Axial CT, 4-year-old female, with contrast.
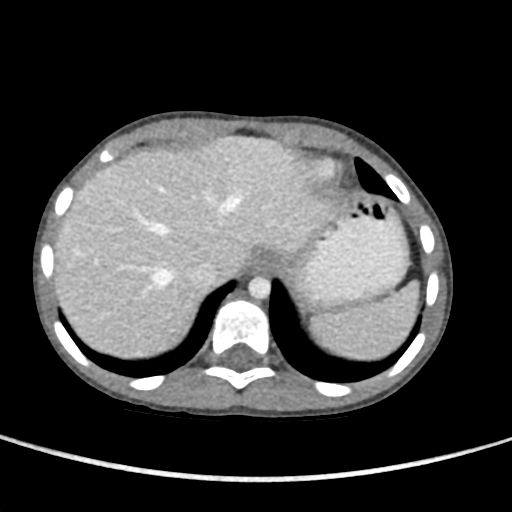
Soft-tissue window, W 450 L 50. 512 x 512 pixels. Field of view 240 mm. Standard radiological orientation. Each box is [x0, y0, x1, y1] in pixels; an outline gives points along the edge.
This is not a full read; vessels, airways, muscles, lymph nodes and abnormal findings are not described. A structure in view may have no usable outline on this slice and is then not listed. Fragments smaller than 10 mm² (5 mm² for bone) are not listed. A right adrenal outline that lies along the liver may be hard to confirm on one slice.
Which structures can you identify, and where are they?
| Label | Position |
|---|---|
| Liver | outline 230,136 270,138 294,149 304,163 315,193 336,201 336,208 291,252 252,245 240,272 223,283 219,282 218,273 211,264 197,265 191,272 190,281 201,300 185,335 172,348 134,359 123,359 93,349 71,325 60,305 55,286 56,239 76,195 97,172 126,156 201,147 |
| Right lung | outline 228,287 230,287 228,291 221,298 213,312 205,338 197,350 180,365 164,373 155,373 152,375 127,375 125,373 119,373 97,363 88,356 83,348 83,346 100,356 106,356 120,362 138,364 141,366 144,364 153,364 157,360 164,360 169,356 174,358 176,356 175,354 186,343 193,332 202,310 208,301 217,292 |
| Vertebral canal | [230, 349, 250, 369] |
| Esophagus | [246, 253, 268, 274] |
| Left lung | outline 274,287 281,291 295,321 294,327 297,332 304,342 321,356 344,365 364,364 368,366 385,362 396,354 397,356 387,366 362,379 327,381 307,375 288,360 272,332 270,301; outline 358,161 361,161 364,164 366,164 385,183 385,185 392,193 391,196 386,195 384,193 378,193 376,191 370,191 362,184 360,176 358,174 358,170 356,168 |
| Stomach | outline 351,189 383,199 395,208 408,242 406,271 398,285 382,297 352,307 304,313 296,305 284,278 284,269 292,256 338,210 |
| Heart | [308, 155, 344, 189] |
| Spleen | outline 415,279 419,283 419,297 413,324 402,343 389,354 377,359 353,359 324,350 309,334 308,322 311,318 371,304 397,293 |
| Bone | [41, 245, 53, 277]; outline 56,322 60,323 64,328 87,361 87,365 84,365 77,361 63,346 55,332 54,324; [55, 188, 72, 215]; [100, 150, 112, 161]; [130, 376, 163, 390]; outline 212,367 227,368 237,373 246,372 254,368 266,367 269,368 273,372 273,374 270,376 253,379 243,387 237,388 224,378 206,373 205,371; [213, 301, 268, 353]; [316, 382, 349, 396]; [386, 174, 409, 203]; outline 419,334 423,334 424,341 418,352 401,371 393,375 389,375 389,373 399,359; [420, 225, 434, 252]; [426, 273, 438, 304] |
| Body surface (skin) | outline 184,110 250,116 300,115 330,120 377,144 417,186 445,234 451,259 452,296 447,323 436,347 418,371 397,390 368,406 327,417 305,419 172,413 122,401 100,391 74,372 58,354 38,315 32,280 35,237 52,192 94,146 116,130 150,115 |